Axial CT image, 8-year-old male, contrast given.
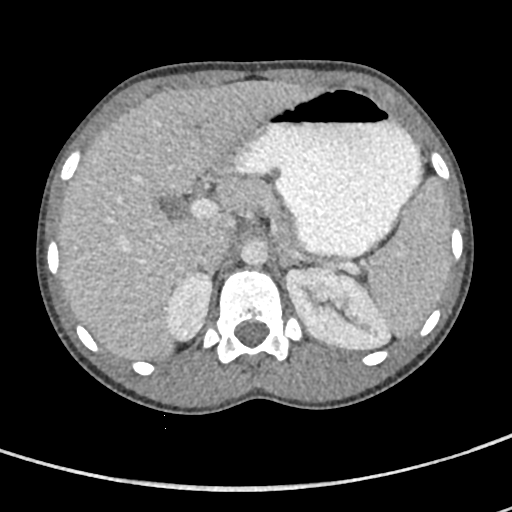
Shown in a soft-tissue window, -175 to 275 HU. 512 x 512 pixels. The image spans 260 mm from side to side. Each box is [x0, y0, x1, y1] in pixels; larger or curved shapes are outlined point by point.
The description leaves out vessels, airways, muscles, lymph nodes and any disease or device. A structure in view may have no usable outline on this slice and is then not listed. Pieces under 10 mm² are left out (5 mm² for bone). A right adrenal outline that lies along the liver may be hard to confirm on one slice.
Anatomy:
| Organ or tissue | Where |
|---|---|
| Liver | outline 254,81 303,84 322,90 270,113 231,152 200,172 184,192 156,197 157,207 172,222 230,216 236,222 229,247 213,273 186,272 166,294 164,320 174,343 169,356 139,360 110,353 76,317 66,297 61,276 59,230 62,203 87,149 111,124 151,96 |
| Gallbladder | [157, 195, 187, 219] |
| Right kidney | [165, 273, 211, 340] |
| Stomach | outline 337,87 360,90 393,114 415,140 423,161 419,186 406,202 389,234 370,252 349,259 319,257 307,252 296,239 286,208 268,180 254,175 222,176 211,170 274,113 |
| Vertebral canal | [238, 322, 265, 347] |
| Pancreas | [275, 218, 292, 246] |
| Left adrenal | [280, 257, 288, 268] |
| Left kidney | outline 313,267 348,276 364,288 389,331 390,339 386,344 366,350 347,349 322,342 307,332 294,308 285,280 291,269 |
| Spleen | outline 430,176 439,178 449,214 450,253 445,285 439,301 425,321 412,333 398,335 390,329 375,302 368,283 368,260 395,234 420,187 |
| Bone | [47, 242, 58, 273]; [61, 152, 79, 179]; [77, 326, 97, 351]; [133, 361, 153, 375]; outline 237,272 268,276 279,296 282,328 286,328 290,318 294,318 298,323 301,335 295,340 287,338 287,354 282,360 266,351 259,351 254,354 242,353 224,363 217,353 218,341 208,347 204,346 204,337 210,328 221,338 217,327 221,293 227,279 with a hole 244,319 263,321 270,330 266,338 254,348 243,345 233,333 235,326; [363, 351, 387, 365]; [420, 310, 439, 335]; [432, 153, 449, 178]; [451, 229, 462, 258] |
| Body surface (skin) | outline 303,59 351,62 385,74 415,99 451,149 465,186 473,232 471,278 452,327 434,352 405,378 376,395 342,407 308,409 253,400 212,413 178,414 146,407 112,391 87,372 65,347 48,316 38,283 38,217 46,181 60,150 105,95 123,81 146,70 185,62 |